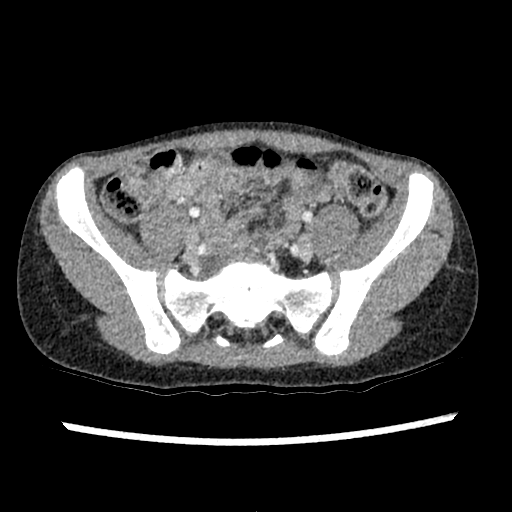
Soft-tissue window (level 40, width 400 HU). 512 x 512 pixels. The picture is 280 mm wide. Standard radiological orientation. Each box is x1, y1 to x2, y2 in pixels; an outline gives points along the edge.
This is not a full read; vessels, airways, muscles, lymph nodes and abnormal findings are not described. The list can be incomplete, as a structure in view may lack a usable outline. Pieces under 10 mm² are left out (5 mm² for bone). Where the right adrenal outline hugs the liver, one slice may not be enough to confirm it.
CT, axial slice, 10 y, girl, contrast-enhanced.
Anatomy:
| Label | Position |
|---|---|
| Large intestine | outline [166, 145, 172, 145, 178, 150, 181, 170, 170, 179, 162, 198, 148, 212, 132, 223, 125, 224, 118, 221, 101, 205, 100, 195, 103, 186, 118, 170]; outline [340, 159, 350, 160, 363, 165, 387, 190, 389, 200, 380, 214, 370, 219, 363, 219, 358, 209, 347, 199, 346, 192, 330, 179, 327, 172, 328, 168] |
| Small intestine | outline [249, 143, 270, 146, 290, 158, 310, 157, 345, 196, 341, 201, 331, 198, 309, 203, 301, 216, 299, 232, 284, 246, 272, 251, 264, 261, 224, 261, 207, 250, 199, 232, 198, 218, 202, 208, 195, 204, 177, 205, 167, 198, 166, 188, 187, 167, 194, 152] |
| Bones | outline [76, 167, 83, 172, 84, 197, 91, 218, 107, 244, 128, 265, 157, 274, 158, 300, 180, 339, 178, 346, 170, 352, 158, 353, 148, 347, 143, 324, 117, 272, 62, 219, 56, 187, 60, 179]; outline [236, 262, 265, 265, 272, 273, 294, 280, 325, 272, 331, 282, 329, 304, 306, 332, 298, 331, 287, 315, 278, 310, 272, 310, 252, 327, 239, 326, 222, 311, 216, 310, 196, 331, 188, 331, 166, 305, 164, 279, 167, 273, 173, 269, 188, 280, 202, 282]; x1=216 y1=336 x2=229 y2=346; x1=264 y1=335 x2=282 y2=347; outline [413, 173, 424, 175, 433, 184, 428, 218, 419, 233, 384, 266, 371, 283, 349, 327, 347, 347, 338, 354, 323, 353, 316, 347, 315, 338, 338, 299, 339, 273, 365, 266, 386, 246, 403, 215, 409, 193, 409, 177] |
| Skin surface | outline [232, 120, 287, 121, 321, 128, 374, 148, 416, 158, 442, 176, 467, 222, 478, 274, 475, 313, 467, 333, 454, 350, 416, 369, 353, 385, 302, 388, 228, 385, 156, 389, 118, 383, 68, 369, 54, 363, 37, 349, 20, 316, 16, 282, 26, 219, 46, 179, 63, 162, 78, 154, 129, 144, 197, 124] |